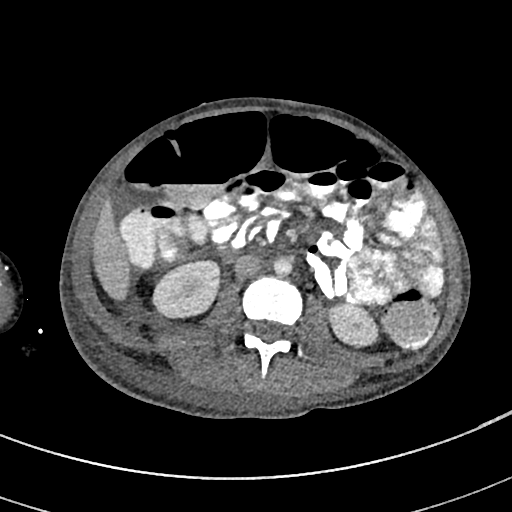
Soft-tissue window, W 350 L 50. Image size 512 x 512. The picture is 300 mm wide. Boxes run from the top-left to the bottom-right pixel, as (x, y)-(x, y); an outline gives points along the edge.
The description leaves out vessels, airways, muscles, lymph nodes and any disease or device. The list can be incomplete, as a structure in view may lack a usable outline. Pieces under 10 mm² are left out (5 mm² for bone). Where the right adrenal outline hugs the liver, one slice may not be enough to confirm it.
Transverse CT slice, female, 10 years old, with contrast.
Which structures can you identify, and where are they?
[{"structure": "liver", "location": ["(93, 200)-(130, 300)"]},
{"structure": "large intestine", "location": ["outline (250, 110) (289, 111) (336, 124) (372, 143) (379, 151) (380, 159) (371, 167) (344, 160) (332, 169) (307, 173) (291, 172) (269, 160) (260, 160) (250, 171) (230, 179) (221, 192) (205, 205) (202, 215) (207, 222) (209, 236) (204, 244) (153, 271) (136, 269) (130, 261) (119, 222) (127, 212) (147, 203) (155, 195) (124, 182) (122, 173) (127, 163) (149, 141) (174, 126) (207, 116)", "outline (408, 289) (419, 290) (432, 298) (440, 312) (440, 320) (435, 332) (422, 347) (416, 350) (406, 350) (395, 343) (387, 334) (381, 322) (381, 313) (385, 305) (396, 294)"]},
{"structure": "right kidney", "location": ["outline (204, 260) (213, 261) (219, 267) (219, 284) (209, 308) (203, 313) (180, 319) (170, 318) (159, 313) (154, 308) (152, 295) (160, 280) (177, 266) (187, 262)"]},
{"structure": "small intestine", "location": ["outline (385, 159) (401, 164) (415, 177) (441, 233) (445, 269) (443, 287) (438, 296) (411, 286) (395, 293) (379, 308) (326, 297) (314, 278) (314, 269) (304, 260) (306, 250) (317, 235) (317, 212) (306, 203) (291, 207) (289, 216) (280, 222) (271, 243) (261, 232) (238, 249) (211, 240) (210, 223) (204, 210) (220, 196) (229, 182) (251, 173) (262, 161) (284, 172) (308, 175) (333, 170) (343, 162) (370, 169)"]},
{"structure": "left kidney", "location": ["(328, 303)-(380, 347)"]},
{"structure": "bones", "location": ["(243, 278)-(301, 324)", "outline (246, 334) (259, 338) (266, 344) (272, 344) (276, 341) (284, 340) (289, 342) (290, 346) (286, 352) (277, 351) (271, 356) (263, 376) (262, 359) (259, 350) (256, 347) (249, 348) (245, 344)"]},
{"structure": "skin surface", "location": ["(1, 254)-(23, 334)", "outline (236, 98) (276, 98) (348, 114) (392, 142) (431, 181) (444, 199) (461, 232) (469, 259) (469, 300) (448, 350) (418, 380) (368, 403) (314, 411) (293, 419) (205, 419) (125, 394) (96, 374) (79, 354) (62, 314) (59, 279) (68, 230) (86, 189) (116, 154) (148, 130) (203, 104)"]}]